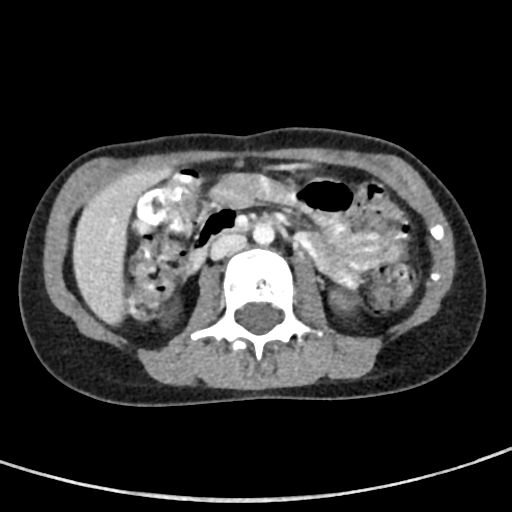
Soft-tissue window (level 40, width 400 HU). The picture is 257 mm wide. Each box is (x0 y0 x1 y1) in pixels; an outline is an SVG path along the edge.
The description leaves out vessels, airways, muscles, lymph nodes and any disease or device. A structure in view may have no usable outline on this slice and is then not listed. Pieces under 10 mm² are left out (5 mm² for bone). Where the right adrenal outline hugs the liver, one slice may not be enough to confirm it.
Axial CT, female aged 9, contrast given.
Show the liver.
Outline M146 166H169L172 172L142 191L131 207L122 263L124 313L118 323L108 324L94 313L78 285L73 259L76 228L86 204L104 183L123 171Z.
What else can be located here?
- Duodenum: outline M222 207L237 210L235 219V224L237 226H244L258 218L271 216L278 219L283 224L289 236L287 239L284 238L273 225L264 221L256 223L246 234L236 232L225 233L216 237L210 243L205 259L199 269L188 275L190 251L196 235L206 217L212 211Z
- Small intestine: outline M234 172L262 174L293 187L317 177L340 178L351 186L353 192V203L347 210L350 230H368L389 242L406 243L408 258L369 268L363 274L359 287L352 290L321 272L295 239V231L315 227L297 209L272 201H259L251 207L237 208L210 199L208 192L213 183L222 175Z
- Large intestine: outline M185 166L202 172L206 212L189 247L183 281L160 313L150 321H143L132 316L126 307V266L139 245L130 219L143 192Z; outline M366 180H379L382 182L393 200L410 219L414 231L409 240L395 242L386 239L372 229H351L348 211L355 201L354 191L358 185Z; outline M403 261L409 262L417 269L419 275L417 287L404 306L398 311L380 317L371 315L358 301L354 293L362 285L365 273L371 268L382 264Z
- Left kidney: (329 287 358 317)
- Bones: outline M262 250L277 254L287 264L293 289L291 311L294 318L309 330L299 336L293 333L286 342L279 339L265 342L259 359L253 342L244 337L236 338L245 344L243 348L237 349L233 348L235 341L225 337L217 339L208 335L192 339L194 332L213 326L226 313L224 281L230 260L242 252Z with a hole M249 301H270L284 310L285 319L266 334L254 335L233 318L234 310Z; (431 225 443 239)
- Skin surface: outline M283 127L332 128L387 140L413 154L446 186L471 227L485 275L483 318L466 354L448 371L417 387L353 399H248L194 405L133 406L89 397L55 378L40 362L26 335L20 314L18 281L30 219L43 193L59 172L78 156L108 144L172 134H249Z